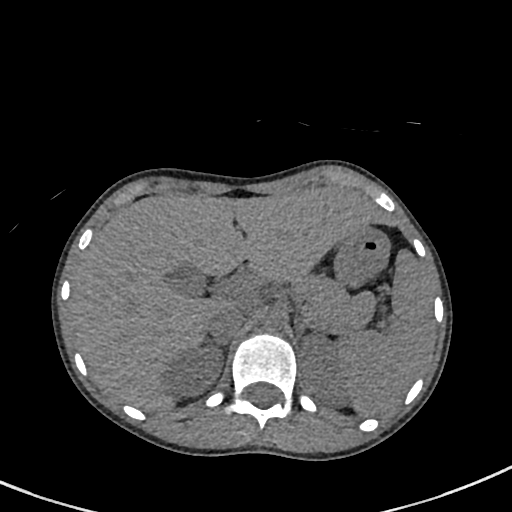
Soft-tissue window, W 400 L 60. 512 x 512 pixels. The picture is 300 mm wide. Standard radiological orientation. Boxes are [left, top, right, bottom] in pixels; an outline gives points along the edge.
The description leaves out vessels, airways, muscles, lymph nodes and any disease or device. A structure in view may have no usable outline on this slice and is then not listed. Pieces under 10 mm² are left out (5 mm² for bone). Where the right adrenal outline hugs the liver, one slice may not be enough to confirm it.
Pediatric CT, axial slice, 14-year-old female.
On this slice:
Liver: outline 316,187 358,190 380,206 396,225 372,223 359,226 337,241 313,267 280,281 263,277 245,264 217,276 191,263 173,266 164,276 164,283 171,292 187,298 221,300 234,309 215,318 198,344 177,353 165,364 161,384 172,400 171,409 165,413 152,413 124,403 98,387 78,346 70,301 80,260 106,222 127,206 153,195 249,198. Right kidney at outline 205,344 217,346 224,354 223,366 219,377 203,394 190,399 177,399 164,386 163,374 166,366 175,356. Gallbladder at [166, 265, 207, 297]. Spinal canal: [246, 381, 280, 408]. Pancreas at outline 312,273 332,279 341,285 350,297 361,291 371,292 375,296 376,306 369,323 358,331 345,334 326,333 311,325 303,315 291,282. Left adrenal gland: [294, 315, 316, 343]. The left kidney is at outline 312,333 326,336 333,342 349,403 347,407 336,408 323,403 310,392 304,382 300,363 300,348 303,338. Stomach: outline 367,226 379,229 389,238 389,259 385,267 373,278 357,287 351,288 336,279 333,269 334,257 350,236. Spleen: outline 402,248 418,258 429,281 433,306 429,346 418,376 398,403 385,414 365,417 358,414 352,405 337,339 366,331 382,331 388,327 395,261. Bones at [61, 282, 69, 299]; [75, 354, 86, 374]; [79, 230, 91, 249]; [124, 406, 144, 419]; [206, 393, 222, 406]; outline 260,335 277,337 286,342 291,348 295,361 295,376 289,398 289,410 283,417 269,417 262,427 253,415 229,409 237,399 247,401 261,410 266,410 276,404 282,408 285,406 287,400 283,391 275,384 264,380 249,383 236,394 233,376 236,352 243,342; [301, 396, 315, 411]; [360, 419, 377, 431]; [376, 193, 393, 210]; [405, 380, 422, 403]; [414, 240, 424, 256]; [435, 298, 443, 321]. Skin surface: outline 317,160 348,162 376,176 406,206 437,252 451,299 451,336 439,379 422,406 378,444 354,455 322,461 265,453 218,456 179,453 134,435 95,408 77,388 62,361 54,334 51,300 54,275 64,246 98,197 126,176 154,168 260,176.